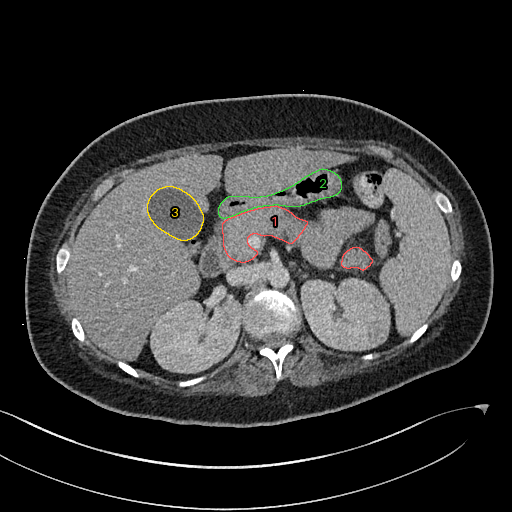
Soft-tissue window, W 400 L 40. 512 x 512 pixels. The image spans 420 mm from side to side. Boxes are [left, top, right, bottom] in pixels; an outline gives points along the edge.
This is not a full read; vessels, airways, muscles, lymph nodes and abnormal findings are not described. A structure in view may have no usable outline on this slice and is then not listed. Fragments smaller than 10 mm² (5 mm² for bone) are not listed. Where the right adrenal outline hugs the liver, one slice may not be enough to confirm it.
Axial CT image, 15 y, boy, contrast given.
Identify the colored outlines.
1: pancreas
2: stomach
3: gallbladder
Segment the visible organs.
- Liver: outline 194,154 216,155 223,159 219,181 206,194 209,201 207,209 205,211 184,189 165,184 149,195 145,211 154,227 184,249 199,274 199,286 193,295 165,310 151,326 140,353 131,361 123,361 97,346 71,310 66,290 70,253 86,218 123,180 154,164; outline 285,147 339,152 351,154 354,158 320,167 289,186 268,194 235,195 227,191 225,169 231,159
- Gallbladder: outline 165,186 173,186 189,194 196,201 203,214 203,222 200,230 190,239 180,240 169,235 158,228 148,215 147,203 150,196 157,189
- Right kidney: outline 189,299 201,304 207,319 218,304 235,299 241,306 241,324 235,344 225,357 195,373 175,373 159,365 150,348 150,336 160,316
- Large intestine: outline 193,239 199,239 202,247 200,252 194,258 190,256 184,245 186,242; outline 364,170 377,170 382,174 381,185 384,194 384,201 378,207 369,208 366,206 359,199 350,185 350,176 356,171; outline 381,217 385,218 389,224 392,237 389,253 383,259 378,260 375,251 374,230 376,223
- Duodenum: outline 218,220 220,220 221,226 222,270 217,276 209,278 204,276 200,272 199,259 212,235 214,225
- Stomach: outline 322,168 334,172 340,178 341,189 333,196 321,198 300,206 277,204 258,206 225,218 220,217 218,214 220,203 228,196 259,197 270,195 293,185 305,176
- Pancreas: outline 270,206 284,208 296,217 307,221 302,232 292,243 271,235 264,236 253,233 247,238 247,242 257,251 257,254 245,262 230,258 223,246 222,223 228,218 241,213; outline 352,247 361,248 372,259 370,265 365,269 362,270 357,267 346,268 341,265 343,254
- Spinal canal: outline 270,332 281,333 285,339 284,342 280,346 274,348 267,346 262,339 266,334
- Small intestine: outline 343,204 370,210 375,214 375,220 370,227 349,236 344,241 331,269 313,265 304,258 297,247 292,245 317,211 322,208 335,208
- Left kidney: outline 347,277 357,277 371,283 389,305 389,335 383,343 371,349 343,350 329,347 315,335 306,320 301,301 302,285 310,279 321,279 337,287
- Spleen: outline 388,168 405,172 424,189 443,217 451,245 450,269 443,293 425,321 407,336 397,331 394,307 379,282 382,267 400,249 401,237 391,217 393,202 383,188 383,177
- Bones: outline 63,249 65,249 69,255 63,268 59,270 57,258; outline 75,319 79,323 83,331 82,339 79,339 72,330 72,321; [119, 362, 136, 375]; [183, 379, 199, 385]; outline 267,290 274,290 286,296 292,302 293,308 289,307 287,309 286,314 270,307 269,302 264,299 255,299 258,294; outline 286,344 289,344 292,347 285,355 281,363 281,373 278,376 271,360 260,352 264,348 269,348 276,353; [412, 325, 426, 340]; outline 438,194 442,194 447,198 451,208 450,210 445,211 437,205 435,200; [451, 261, 460, 279]
- Skin surface: outline 268,94 321,94 367,104 410,125 451,159 481,207 491,241 493,292 487,321 477,343 453,365 386,393 345,409 275,425 212,427 135,417 101,407 66,388 44,370 34,353 24,302 30,236 50,189 85,147 131,118 186,102